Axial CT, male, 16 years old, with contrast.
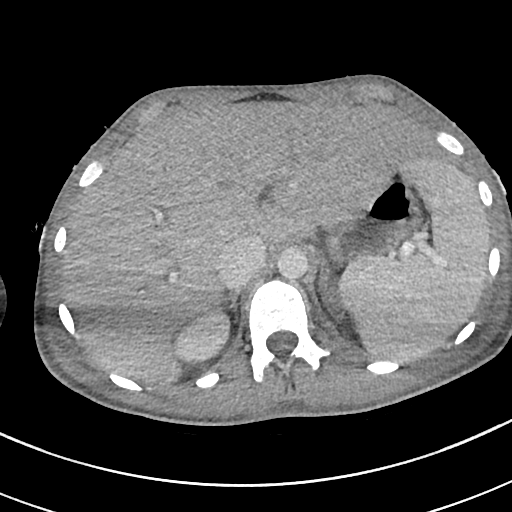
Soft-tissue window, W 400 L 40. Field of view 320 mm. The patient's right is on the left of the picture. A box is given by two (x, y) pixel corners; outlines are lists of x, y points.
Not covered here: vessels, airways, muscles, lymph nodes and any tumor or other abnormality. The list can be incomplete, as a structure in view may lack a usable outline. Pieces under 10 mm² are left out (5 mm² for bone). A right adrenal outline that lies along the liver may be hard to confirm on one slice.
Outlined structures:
Liver: outline (270, 102) (389, 104) (419, 125) (454, 160) (447, 162) (432, 156) (411, 158) (394, 167) (382, 188) (336, 225) (275, 249) (242, 285) (227, 287) (215, 306) (196, 313) (181, 324) (172, 342) (173, 355) (181, 368) (174, 381) (155, 384) (118, 374) (89, 351) (68, 305) (64, 256) (70, 223) (79, 204) (127, 144) (174, 108) (190, 104); area 225.5 cm². The right kidney is at outline (216, 311) (224, 314) (228, 321) (227, 338) (221, 348) (210, 358) (201, 361) (190, 362) (178, 357) (174, 345) (180, 331) (199, 316); area 8.0 cm². Right adrenal: (229, 288)-(239, 310). Vertebral canal: outline (280, 331) (288, 331) (295, 338) (295, 344) (292, 350) (284, 355) (273, 353) (268, 347) (269, 338) (274, 333). Left adrenal: outline (322, 258) (326, 259) (330, 266) (328, 282) (337, 289) (341, 300) (343, 316) (339, 321) (336, 321) (332, 317) (324, 305) (318, 291) (318, 276); area 3.5 cm². Stomach: outline (396, 168) (406, 177) (419, 204) (419, 227) (389, 251) (358, 257) (336, 265) (328, 248) (326, 235) (368, 204) (385, 187); area 19.1 cm². Spleen at outline (420, 157) (444, 162) (467, 175) (474, 184) (488, 240) (485, 274) (474, 310) (442, 343) (418, 357) (403, 360) (382, 358) (367, 350) (356, 322) (344, 306) (338, 284) (355, 260) (384, 257) (416, 263) (433, 252) (432, 211) (403, 168) (408, 161); area 66.4 cm². The bone is at (54, 227)-(65, 251); outline (61, 304) (65, 306) (71, 316) (74, 328) (73, 333) (71, 333) (66, 328) (60, 318) (59, 307); outline (94, 162) (98, 167) (101, 168) (100, 174) (88, 185) (80, 185) (80, 179) (86, 168); outline (113, 373) (131, 380) (139, 386) (140, 389) (131, 390) (119, 386) (110, 377) (110, 375); (196, 373)-(218, 387); outline (274, 280) (289, 284) (299, 292) (305, 306) (309, 336) (319, 348) (328, 353) (318, 359) (319, 365) (314, 369) (301, 356) (297, 357) (292, 353) (298, 344) (298, 336) (289, 329) (280, 328) (266, 338) (266, 347) (273, 357) (263, 368) (261, 380) (257, 381) (253, 375) (251, 363) (253, 353) (249, 321) (251, 301) (259, 287); outline (378, 361) (396, 363) (398, 366) (393, 371) (383, 374) (375, 373) (368, 369) (367, 367) (370, 364); outline (442, 133) (453, 137) (460, 144) (463, 149) (460, 154) (450, 151) (438, 141) (438, 137); (455, 322)-(474, 344); (478, 182)-(491, 205); (488, 248)-(499, 275). The body surface (skin) is at (1, 284)-(6, 316); outline (357, 74) (391, 78) (429, 102) (471, 140) (503, 184) (511, 210) (509, 343) (471, 373) (395, 405) (353, 415) (282, 417) (240, 425) (178, 425) (121, 413) (80, 395) (49, 371) (38, 351) (34, 333) (40, 231) (71, 170) (107, 128) (139, 99) (164, 88) (205, 84) (301, 84).